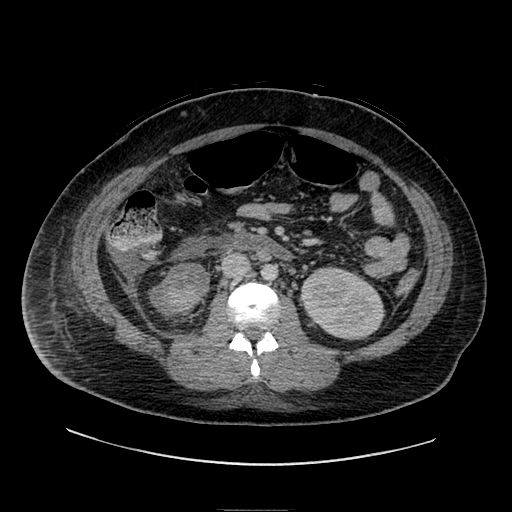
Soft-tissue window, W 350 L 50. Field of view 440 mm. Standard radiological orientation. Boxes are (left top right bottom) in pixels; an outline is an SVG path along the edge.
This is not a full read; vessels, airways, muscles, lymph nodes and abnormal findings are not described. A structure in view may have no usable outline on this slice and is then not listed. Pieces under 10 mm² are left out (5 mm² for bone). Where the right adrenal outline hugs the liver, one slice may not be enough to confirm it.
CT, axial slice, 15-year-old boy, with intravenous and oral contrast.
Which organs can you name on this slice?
Duodenum, small bowel, large bowel, right kidney and left kidney.
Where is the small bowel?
Outline M248 203H288L293 205L287 211L274 215L267 221H264L259 218L236 215V209L240 205Z; outline M337 191L345 193L353 192L357 195L358 199L344 211H332L328 206V199L333 192Z; outline M368 169H373L377 173L380 180L378 190L388 201L393 209L395 221L392 227L380 225L374 221L371 207V192L368 190H361L359 187L360 177Z; outline M397 232H405L411 245L405 267L399 271H395L381 277H374L368 274L363 269L362 265L373 256L365 252L364 245L366 242L371 237L376 235L386 236L392 241Z; area 29.2 cm².
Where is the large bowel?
Outline M138 189L152 190L157 201L156 217L162 230V238L156 243L160 249V254L155 259H144L134 248L128 250L116 249L107 240L108 226L119 214L127 197Z; outline M255 130L298 133L317 138L355 154L361 161V171L347 183L330 188L300 179L281 160L241 193L225 195L208 188L200 196L198 206L175 199V193L188 174L191 150Z; outline M410 266L419 270L417 279L405 295L402 297H397L393 294L394 289L404 272Z; area 84.1 cm².
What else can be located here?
Duodenum: outline M230 233H252L269 236L286 248L292 254L293 257L290 260H284L273 256L268 251L265 250L244 251L234 249L230 246L228 241V234Z; area 7.6 cm²
Right kidney: outline M188 262L200 264L206 269L209 276L207 290L203 297L190 308V313L187 316L172 319L162 314L150 301L148 296L150 291L165 279L172 267Z; area 17.4 cm²
Left kidney: outline M330 267L340 268L357 276L376 291L384 313L380 325L370 334L355 339L337 337L319 325L306 311L301 299L303 283L314 272Z; area 32.9 cm²
Bone: outline M249 283H256L267 286L274 292L277 300L275 303L270 304L262 311L263 319L259 318L256 320L252 317V320L242 319L238 321L235 318L237 312L233 307L229 305L228 300L230 295L237 288Z; outline M237 333H240L249 342L252 350L251 355L245 350H235L230 347V344Z; (250 360 259 376); outline M267 332L271 334L278 345L271 351H263L259 354L257 352V344L263 339Z
Body surface (skin): outline M252 86L317 92L368 106L394 121L422 145L461 196L483 253L487 280L485 309L479 328L451 377L433 395L387 413L339 423L270 427L257 424L210 425L141 413L76 389L55 377L36 355L22 318V280L38 230L66 185L114 140L154 112L208 92Z